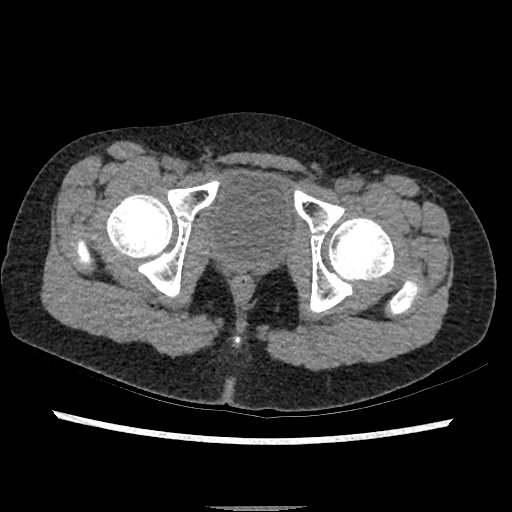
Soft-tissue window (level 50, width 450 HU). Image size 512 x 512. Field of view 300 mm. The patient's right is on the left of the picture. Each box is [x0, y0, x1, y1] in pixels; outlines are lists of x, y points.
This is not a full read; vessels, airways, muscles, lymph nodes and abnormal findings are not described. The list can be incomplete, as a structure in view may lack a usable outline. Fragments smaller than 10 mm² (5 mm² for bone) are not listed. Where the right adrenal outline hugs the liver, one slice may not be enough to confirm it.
Axial CT image, 9 y, female.
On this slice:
Urinary bladder: outline 231,169 275,174 289,184 291,229 286,248 274,263 229,262 212,252 210,221 222,173. The rectum is at [230, 275, 254, 306]. Uterus and cervix: [226, 264, 261, 273]. Right proximal femur at [78, 241, 90, 262]; outline 133,195 146,195 156,199 164,206 171,219 171,230 166,245 159,251 145,257 134,257 124,253 114,245 107,232 107,223 113,210 123,200. Left femoral head: outline 354,219 367,219 374,222 388,237 392,247 393,260 391,267 383,275 366,279 349,279 342,276 333,266 329,254 330,240 343,223; outline 407,280 413,282 416,285 417,290 408,308 401,312 393,313 390,309 390,301 395,294 404,286. Other bones at outline 212,181 218,182 215,196 207,206 200,208 194,214 190,222 191,227 181,267 180,289 174,296 169,296 160,291 138,268 142,264 158,258 163,253 169,253 175,247 179,233 178,218 168,201 168,192 203,185; outline 296,190 343,208 340,217 323,233 320,256 325,268 349,284 352,292 330,308 320,312 313,311 310,308 312,287 311,230 309,224 295,208 294,193. Outer skin contour: outline 236,112 293,118 367,150 430,170 453,184 479,219 493,257 495,301 491,320 482,338 431,375 408,387 354,405 303,412 252,411 162,397 77,366 19,339 1,297 1,257 20,205 45,164 69,143 94,132 177,124.